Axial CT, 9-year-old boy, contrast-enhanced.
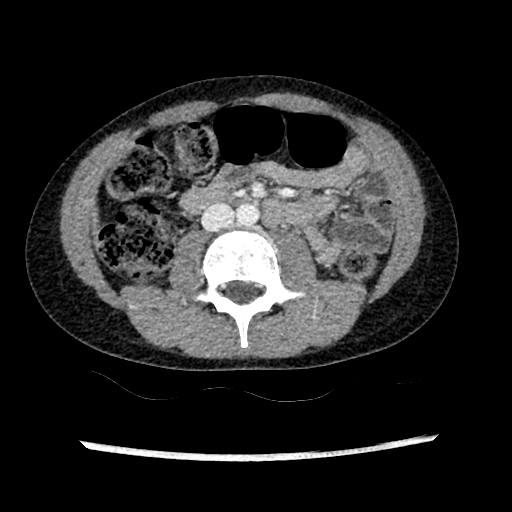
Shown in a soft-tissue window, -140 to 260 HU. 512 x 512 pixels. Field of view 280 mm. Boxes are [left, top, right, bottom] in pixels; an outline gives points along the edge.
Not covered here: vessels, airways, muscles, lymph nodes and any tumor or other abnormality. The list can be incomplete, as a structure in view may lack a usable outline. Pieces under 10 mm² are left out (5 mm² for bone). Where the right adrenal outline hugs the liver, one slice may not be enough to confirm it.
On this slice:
Liver: [91, 201, 98, 245]. The large intestine is at outline 241,102 336,117 347,130 344,156 328,167 303,169 291,162 284,144 274,154 242,165 228,163 218,155 204,171 175,176 169,189 153,198 167,211 179,235 169,268 143,282 128,281 108,269 98,257 96,245 99,226 121,204 109,196 104,187 104,179 113,164 141,134 151,136 171,158 174,155 173,135 178,126 190,120 210,125 216,111; [337, 248, 377, 281]; 56.2 cm². Small intestine at outline 354,136 362,139 375,155 393,194 395,228 385,253 375,253 364,247 348,247 333,266 324,268 317,263 299,228 289,223 267,228 261,223 260,209 264,198 289,199 304,191 332,194 339,198 340,210 361,215 364,210 349,188 301,188 257,178 231,192 235,197 250,195 253,198 251,202 235,206 213,202 196,215 183,212 178,205 184,192 205,186 226,164 247,166 265,160 303,171 334,168 346,158 349,141; 36.3 cm². Bones: outline 234,231 255,234 268,241 275,250 282,285 298,294 273,303 266,311 255,313 249,320 247,345 244,347 240,343 240,333 234,318 199,297 208,290 208,280 203,271 208,249 218,237 with a hole 233,279 257,282 266,291 252,302 238,305 221,296 215,289. Skin surface: outline 248,75 299,78 349,94 390,118 420,146 445,186 457,225 457,263 444,300 416,331 385,349 338,363 302,369 169,369 115,357 77,340 43,309 34,294 26,268 28,228 47,183 82,142 137,104 191,82.